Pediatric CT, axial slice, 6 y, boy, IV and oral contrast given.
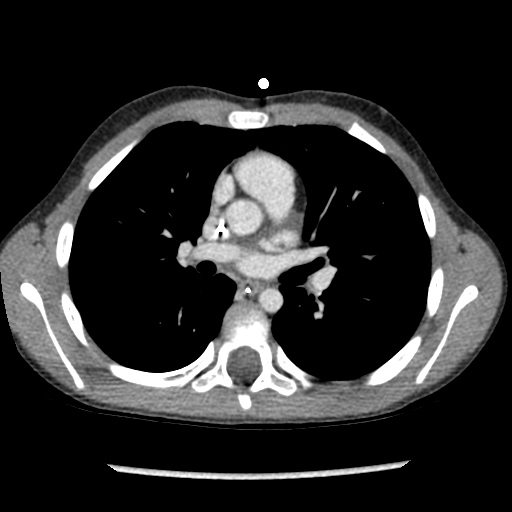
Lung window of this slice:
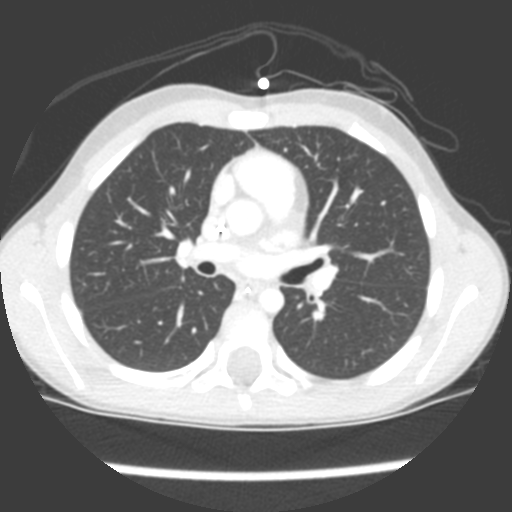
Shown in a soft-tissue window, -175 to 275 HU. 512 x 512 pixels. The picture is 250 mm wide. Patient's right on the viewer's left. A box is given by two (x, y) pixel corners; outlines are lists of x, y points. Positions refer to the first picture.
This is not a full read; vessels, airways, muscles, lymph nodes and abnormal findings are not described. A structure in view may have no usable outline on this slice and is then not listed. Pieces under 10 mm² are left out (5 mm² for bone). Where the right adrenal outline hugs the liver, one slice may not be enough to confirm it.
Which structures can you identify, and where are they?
- Right lung: outline (175, 122) (241, 131) (240, 140) (245, 152) (231, 158) (219, 170) (211, 187) (201, 232) (193, 241) (183, 239) (175, 252) (175, 261) (182, 268) (191, 267) (199, 274) (199, 264) (210, 262) (215, 268) (211, 275) (227, 277) (235, 285) (235, 290) (215, 336) (192, 361) (176, 369) (147, 371) (117, 361) (90, 334) (72, 294) (70, 255) (80, 215) (96, 189) (151, 132) with a hole (163, 225) (174, 235) (171, 240) (157, 235) with a hole (181, 305) (184, 314) (182, 324) (177, 326) (175, 316)
- Heart: outline (252, 150) (263, 150) (286, 161) (299, 176) (306, 192) (305, 220) (296, 254) (283, 271) (269, 277) (246, 275) (226, 267) (212, 255) (202, 238) (220, 173) (231, 161)
- Vertebral canal: (228, 348)-(262, 384)
- Esophagus: (236, 278)-(258, 300)
- Left lung: outline (277, 126) (337, 128) (387, 157) (403, 175) (417, 203) (429, 243) (429, 280) (423, 312) (413, 332) (388, 359) (355, 377) (328, 379) (308, 372) (286, 354) (272, 330) (274, 317) (284, 305) (281, 287) (287, 284) (281, 281) (283, 274) (318, 258) (322, 260) (320, 267) (294, 286) (302, 288) (311, 299) (310, 303) (316, 305) (311, 313) (313, 319) (321, 320) (326, 308) (321, 299) (322, 293) (338, 272) (328, 254) (332, 247) (327, 243) (316, 243) (320, 222) (338, 191) (338, 185) (333, 184) (313, 228) (306, 236) (308, 192) (298, 168) (257, 143) (246, 151) (242, 148) (243, 138) (249, 130) with a hole (356, 187) (362, 192) (351, 202) (349, 198) with a hole (378, 251) (383, 253) (370, 262) (357, 255)
- Bone: outline (25, 282) (31, 284) (40, 295) (49, 327) (64, 355) (82, 381) (82, 387) (78, 387) (76, 385) (72, 375) (60, 357) (47, 330) (46, 323) (41, 312) (33, 302) (22, 294) (20, 286); (56, 223)-(72, 265); outline (63, 295) (66, 295) (69, 298) (79, 314) (82, 332) (86, 342) (85, 343) (83, 343) (75, 335) (68, 323) (61, 305) (61, 299); outline (129, 145) (131, 145) (131, 148) (121, 160) (95, 187) (91, 188) (89, 186) (89, 183) (99, 169) (117, 153); outline (211, 342) (213, 343) (214, 350) (213, 359) (181, 386) (176, 385) (161, 388) (137, 384) (115, 375) (112, 371) (112, 366) (114, 365) (148, 373) (165, 373) (179, 370) (194, 362) (205, 351); outline (255, 321) (258, 321) (266, 328) (265, 341) (271, 352) (272, 367) (279, 374) (292, 380) (296, 389) (289, 395) (281, 394) (270, 387) (254, 391) (251, 388) (262, 372) (260, 355) (248, 345) (241, 345) (228, 353) (225, 367) (231, 383) (229, 385) (215, 384) (206, 391) (196, 391) (192, 387) (192, 383) (216, 365) (220, 348) (225, 342) (231, 340) (236, 327) (247, 328); (229, 111)-(267, 128); (238, 395)-(251, 409); outline (278, 347) (302, 373) (301, 375) (308, 383) (307, 386) (304, 386) (300, 380) (280, 366) (277, 358); (349, 123)-(384, 151); outline (414, 338) (419, 339) (419, 345) (417, 351) (406, 365) (397, 374) (387, 381) (379, 384) (370, 383) (374, 373); outline (469, 285) (473, 285) (476, 287) (478, 291) (476, 297) (468, 302) (458, 312) (449, 329) (440, 352) (428, 370) (425, 377) (420, 383) (417, 383) (416, 379) (418, 374) (434, 354) (444, 336) (452, 310) (456, 302) (462, 292); (419, 196)-(435, 235); (428, 270)-(443, 314)
- Body surface (skin): outline (180, 85) (203, 86) (254, 99) (297, 91) (337, 91) (365, 98) (393, 115) (420, 145) (452, 197) (493, 241) (510, 276) (510, 292) (503, 311) (488, 340) (470, 364) (437, 391) (393, 413) (369, 421) (344, 424) (190, 425) (91, 407) (62, 393) (42, 378) (21, 354) (1, 303) (1, 235) (51, 189) (84, 141) (110, 114) (148, 93)